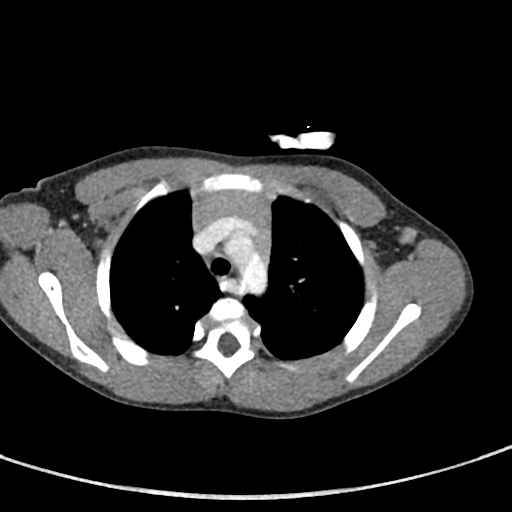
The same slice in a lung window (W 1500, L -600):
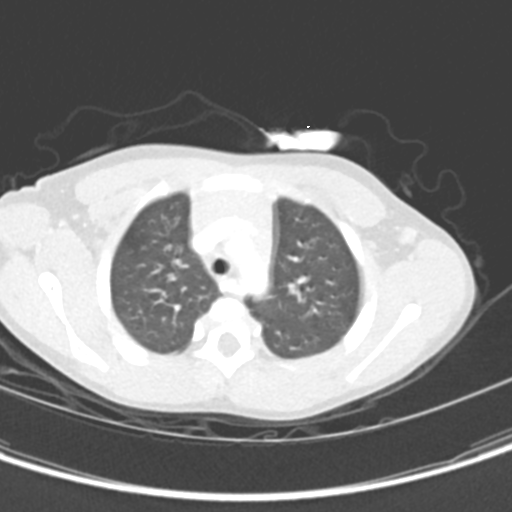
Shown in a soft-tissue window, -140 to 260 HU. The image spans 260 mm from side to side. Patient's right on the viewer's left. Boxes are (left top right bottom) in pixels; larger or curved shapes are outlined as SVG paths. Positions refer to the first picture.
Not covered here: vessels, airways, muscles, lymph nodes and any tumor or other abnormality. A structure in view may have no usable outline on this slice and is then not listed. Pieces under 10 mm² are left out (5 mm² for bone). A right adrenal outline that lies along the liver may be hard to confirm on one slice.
Axial CT, male, 4 years old, with contrast.
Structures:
[{"structure": "right lung", "location": ["outline M177 192H184L189 197V245L220 294L194 322L191 339L182 351L158 353L141 345L117 317L112 306L110 271L116 248L138 213L150 203Z"]},
{"structure": "thymus", "location": ["outline M216 191L249 192L262 196L266 200L270 212V241L267 260H265L262 254L261 233L259 229L245 218L227 215L200 229L196 230L194 228L193 214L197 198Z"]},
{"structure": "spinal canal", "location": ["(217 334 239 356)"]},
{"structure": "esophagus", "location": ["(220 275 242 293)"]},
{"structure": "left lung", "location": ["outline M279 198L313 206L322 212L343 237L359 272V306L353 322L334 345L303 357L286 358L272 352L264 342L262 324L250 313L251 300L271 297L268 293L274 248V205Z with a hole M302 275L308 279L298 286L302 296L299 302L287 285Z"]},
{"structure": "bones", "location": ["outline M44 272L52 274L59 282L62 296V307L67 322L75 335L105 363L108 367L105 371L101 370L95 365L78 359L72 353L66 325L55 312L49 298L38 282V278Z", "(96 255 109 316)", "outline M115 337H119L120 339L131 342L141 348L146 354L145 358L147 362L142 365H138L133 364L125 359L113 342V339Z", "outline M161 183L164 185L166 192L154 195L140 207L136 208L141 199L148 192Z", "(194 322 203 339)", "outline M227 298L235 300L243 308V313L238 319L249 332L248 348L253 352V357L238 366L229 377L213 362L195 354L204 346L212 330L233 321L230 318L218 320L210 314L212 307L219 300Z with a hole M225 330L230 331L241 345L231 357L227 358L216 348L218 338Z", "(204 174 261 191)", "(340 223 363 262)", "outline M373 296H375V309L371 325L367 333L358 345L351 351H348L345 343V338L356 322L364 306L372 301Z", "outline M412 303L419 307V315L397 332L383 349L356 377L352 381H349L347 377L351 372L378 346L395 325L403 309L408 304Z"]},
{"structure": "skin surface", "location": ["outline M149 145L197 148L240 157L328 155L360 167L441 229L459 248L473 283L472 300L465 318L443 346L404 376L361 397L303 417L267 419L214 411L148 409L114 401L82 385L1 325L0 198L3 194L101 156Z"]}]